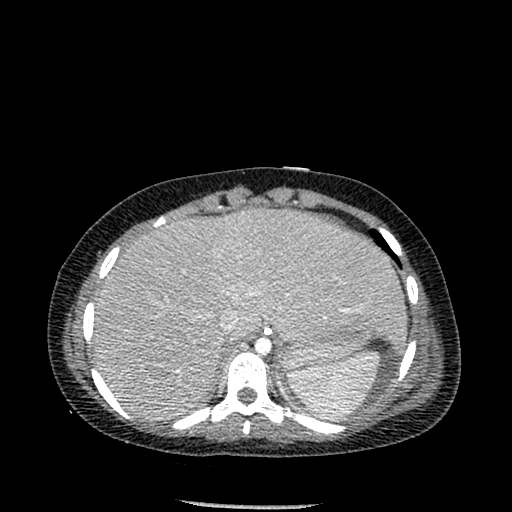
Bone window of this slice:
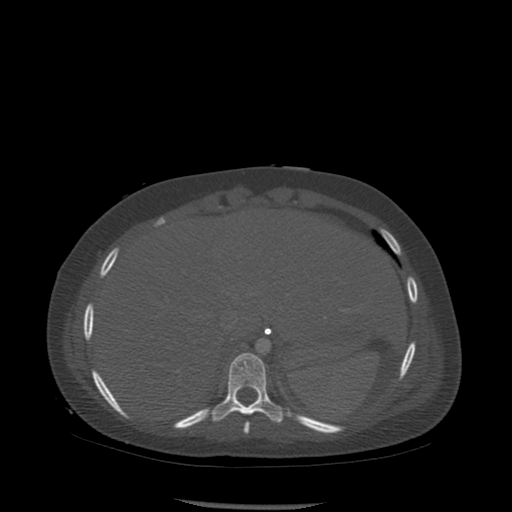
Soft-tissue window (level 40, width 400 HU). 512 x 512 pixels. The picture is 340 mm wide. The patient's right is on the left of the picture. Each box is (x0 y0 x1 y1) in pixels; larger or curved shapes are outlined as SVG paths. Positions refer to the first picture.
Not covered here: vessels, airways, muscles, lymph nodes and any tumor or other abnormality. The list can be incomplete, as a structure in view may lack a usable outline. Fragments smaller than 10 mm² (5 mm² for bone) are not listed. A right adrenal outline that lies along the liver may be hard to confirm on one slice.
Axial CT image, female, 10 years old, IV contrast given.
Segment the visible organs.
Vertebral canal at outline M243 388H250L255 391L256 397L253 401L249 403H243L238 400L237 393L240 389Z. The left lung is at (373 233 388 249). The esophagus is at outline M264 321L271 322L275 325L276 331L271 337L262 336L258 332V325Z. The liver is at outline M260 208L290 209L323 218L378 249L393 266L399 281L407 316L404 348L400 352L395 351L376 329L359 320L339 321L310 337L291 342L281 336L272 319H263L249 332L225 344L211 393L200 406L168 420H151L136 415L111 391L100 372L95 354L96 311L110 272L131 245L155 230L184 220L224 217Z. Spleen at outline M365 351L379 354L375 377L359 406L341 419L327 420L312 413L297 397L286 378L289 370L333 363Z. Stomach: outline M345 323L358 324L366 330L364 342L355 351L337 359L300 366H291L284 362L283 354L290 346L315 338Z. Bone at outline M90 303L93 305L94 321L91 336L89 339H86L83 333V316L86 306Z; outline M93 370H95L100 375L104 383L116 399V401L128 417H125L116 411L100 393L92 377Z; outline M114 248H118L117 257L108 272L102 277L99 273L101 265L106 256Z; (154 217 165 226); outline M243 352H250L258 357L265 370L266 391L269 399L274 404L288 409L291 415H284L282 420L277 423L261 412L255 411L251 414H243L233 411L218 421H213L212 415L209 414L205 419L189 427L176 428L174 424L182 418L204 408L211 411L225 399L228 392L227 366Z with a hole M245 385L257 392L256 399L247 406L241 403L236 396L238 390Z; (243 421 249 433); outline M298 415H307L322 422L340 426L341 429L337 432L329 434L318 432L300 423L296 418V416Z; outline M381 228L386 230L393 236L400 247L401 253L398 254L391 248L380 231Z; outline M412 342L415 344V352L406 373L402 378H400L401 362L408 345Z; outline M410 276L414 279L418 290V297L415 302L410 300L407 292L406 280Z. Body surface (skin) at outline M259 166H294L367 184L395 203L431 246L455 315L461 369L450 407L425 432L386 447L342 455L274 459L237 455L187 457L137 447L105 435L86 422L62 394L48 355V310L58 272L83 234L121 200L153 184L183 176Z.